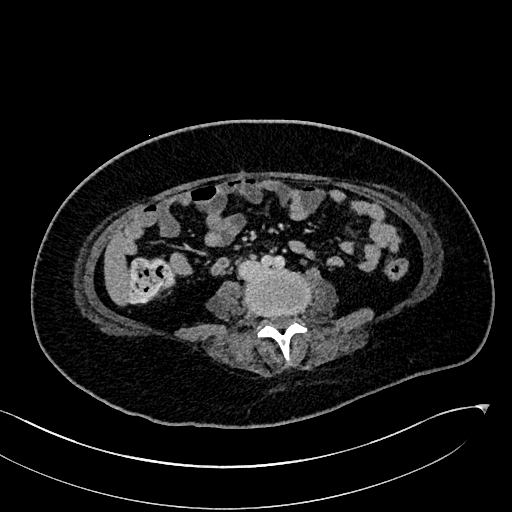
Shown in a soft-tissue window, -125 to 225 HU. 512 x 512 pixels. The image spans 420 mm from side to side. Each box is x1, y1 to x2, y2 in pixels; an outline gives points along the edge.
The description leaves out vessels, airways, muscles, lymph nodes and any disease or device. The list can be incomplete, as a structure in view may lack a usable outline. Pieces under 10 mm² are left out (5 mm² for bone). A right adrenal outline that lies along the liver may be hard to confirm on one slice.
CT, axial slice, boy aged 15, with contrast.
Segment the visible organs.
| Label | Position |
|---|---|
| Liver | x1=104 y1=230 x2=128 y2=305 |
| Small bowel | outline [244, 177, 276, 179, 291, 188, 311, 185, 322, 190, 338, 189, 346, 198, 339, 203, 328, 194, 305, 219, 296, 221, 280, 206, 273, 191, 264, 190, 260, 203, 252, 203, 238, 192, 231, 192, 221, 215, 228, 216, 238, 211, 246, 218, 247, 224, 232, 242, 220, 248, 204, 243, 208, 230, 205, 223, 207, 215, 197, 211, 193, 204, 174, 202, 169, 210, 180, 223, 179, 235, 160, 236, 155, 223, 135, 241, 137, 253, 124, 254, 124, 227, 144, 206, 203, 185]; x1=170 y1=251 x2=193 y2=276; x1=211 y1=256 x2=229 y2=275; outline [289, 240, 299, 240, 304, 242, 307, 248, 315, 250, 316, 258, 313, 261, 300, 253, 293, 252, 288, 245]; x1=325 y1=256 x2=345 y2=267; x1=338 y1=240 x2=356 y2=255; outline [354, 199, 368, 200, 383, 206, 385, 209, 385, 219, 395, 225, 402, 235, 402, 241, 398, 245, 398, 250, 395, 253, 391, 253, 385, 247, 381, 248, 378, 265, 374, 270, 369, 272, 360, 269, 356, 264, 364, 261, 365, 244, 373, 242, 368, 234, 372, 220, 370, 217, 359, 215, 352, 210, 350, 207, 350, 200] |
| Large bowel | x1=129 y1=257 x2=176 y2=304; x1=383 y1=254 x2=408 y2=281 |
| Bone | outline [294, 323, 299, 324, 306, 330, 304, 332, 294, 333, 289, 339, 288, 359, 284, 356, 279, 344, 272, 337, 258, 336, 258, 332, 267, 325, 271, 326, 280, 334, 283, 335, 286, 330] |
| Body surface (skin) | outline [243, 119, 304, 120, 360, 132, 412, 154, 450, 185, 471, 214, 483, 239, 495, 292, 489, 332, 471, 359, 455, 367, 402, 381, 309, 419, 250, 429, 162, 425, 125, 413, 77, 387, 50, 362, 34, 331, 30, 288, 34, 264, 46, 230, 67, 196, 99, 166, 141, 142, 197, 124] |